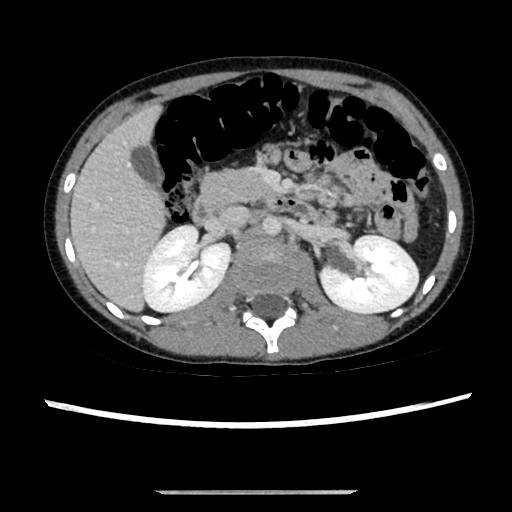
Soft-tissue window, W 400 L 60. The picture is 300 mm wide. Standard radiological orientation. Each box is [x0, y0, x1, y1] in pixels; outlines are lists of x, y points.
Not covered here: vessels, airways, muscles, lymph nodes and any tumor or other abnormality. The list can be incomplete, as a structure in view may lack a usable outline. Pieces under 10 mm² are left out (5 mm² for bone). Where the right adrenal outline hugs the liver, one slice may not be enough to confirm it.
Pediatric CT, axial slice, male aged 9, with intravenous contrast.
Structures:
| Organ or tissue | Where |
|---|---|
| Spinal canal | [251, 292, 284, 319] |
| Liver | outline 153,104 159,104 161,111 151,128 149,140 135,143 130,148 128,163 133,174 159,196 164,224 145,257 140,273 144,306 139,312 132,312 105,297 86,273 72,240 70,204 78,174 94,148 121,122 |
| Gallbladder | [130, 144, 160, 186] |
| Pancreas | [216, 166, 271, 202] |
| Duodenum | outline 212,171 215,171 216,173 214,176 215,187 221,198 229,205 218,215 212,215 201,226 198,226 192,218 194,202 200,192 201,180 207,173; [264, 195, 316, 220] |
| Small intestine | outline 310,136 323,138 344,151 363,145 387,174 403,180 415,202 419,221 417,238 403,242 379,232 371,210 356,206 352,192 331,171 315,167 298,173 288,169 284,162 284,151 287,148 304,148; [314, 208, 338, 226] |
| Large intestine | outline 269,71 298,86 300,99 297,107 254,146 233,150 220,160 202,164 192,181 189,219 172,223 165,213 159,191 163,173 153,145 158,118 173,98 204,94 218,84; outline 315,88 351,94 391,112 427,156 427,169 432,179 428,195 423,199 418,198 403,178 390,174 377,162 366,145 359,143 343,147 335,144 322,129 311,127 307,122 306,108 308,97 |
| Right kidney | outline 183,224 192,225 198,231 190,256 193,259 198,258 202,248 215,242 224,242 230,249 229,262 219,284 204,299 178,311 158,311 150,307 144,298 144,267 159,240 170,230 |
| Left kidney | outline 366,234 383,236 398,244 412,259 419,274 413,293 402,304 383,312 357,313 339,307 328,297 319,278 320,270 327,264 333,265 350,278 364,275 366,264 356,255 354,241 |
| Skeleton | [64, 174, 75, 192]; [65, 239, 74, 261]; [106, 302, 123, 318]; [142, 316, 159, 324]; outline 289,308 295,312 295,317 293,319 294,323 293,325 284,328 280,332 276,342 278,350 274,352 269,352 268,344 265,338 258,331 248,327 243,319 243,316 246,312 248,312 253,317 261,319 270,328 276,320 285,315 286,311; [392, 309, 402, 316]; [422, 276, 434, 293]; [433, 154, 446, 170]; [448, 211, 456, 232] |
| Outer skin contour | outline 229,56 314,56 369,66 410,90 450,139 465,168 471,189 471,250 451,295 409,335 365,354 312,365 261,367 178,363 139,351 109,334 74,303 60,284 46,248 44,202 54,166 72,134 105,98 135,80 184,64 |